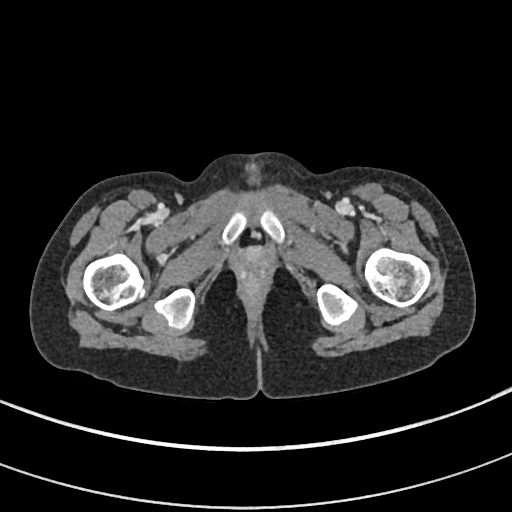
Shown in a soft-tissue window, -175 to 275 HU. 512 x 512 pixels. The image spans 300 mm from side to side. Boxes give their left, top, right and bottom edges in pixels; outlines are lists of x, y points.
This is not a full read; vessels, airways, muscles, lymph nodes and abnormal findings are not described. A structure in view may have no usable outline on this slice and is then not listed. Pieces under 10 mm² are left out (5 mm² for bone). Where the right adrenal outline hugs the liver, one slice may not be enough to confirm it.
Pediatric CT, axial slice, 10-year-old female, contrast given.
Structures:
| Structure | Location |
|---|---|
| Rectum | left=243, top=273, right=261, bottom=298 |
| Right proximal femur | outline (117, 254) (126, 256) (137, 268) (143, 283) (144, 295) (142, 298) (119, 307) (105, 309) (97, 305) (86, 293) (84, 289) (84, 274) (86, 268) (91, 263) |
| Left proximal femur | outline (380, 249) (388, 249) (414, 256) (427, 266) (429, 282) (413, 303) (398, 306) (371, 290) (365, 277) (366, 264) (370, 256) |
| Other bones | left=155, top=288, right=193, bottom=328; left=223, top=214, right=245, bottom=242; outline (266, 212) (270, 212) (280, 223) (283, 230) (283, 236) (281, 239) (278, 238) (280, 232) (274, 225) (272, 225) (270, 228) (274, 234) (273, 235) (271, 235) (262, 225) (261, 218); left=318, top=284, right=356, bottom=324 |
| Outer skin contour | outline (250, 152) (284, 154) (321, 173) (350, 166) (369, 166) (399, 172) (420, 182) (453, 221) (471, 266) (475, 316) (465, 340) (424, 371) (406, 379) (352, 393) (297, 401) (267, 397) (244, 401) (168, 399) (126, 391) (53, 365) (38, 350) (32, 336) (30, 292) (42, 253) (74, 203) (89, 188) (108, 178) (135, 172) (164, 172) (190, 178) (223, 156) |